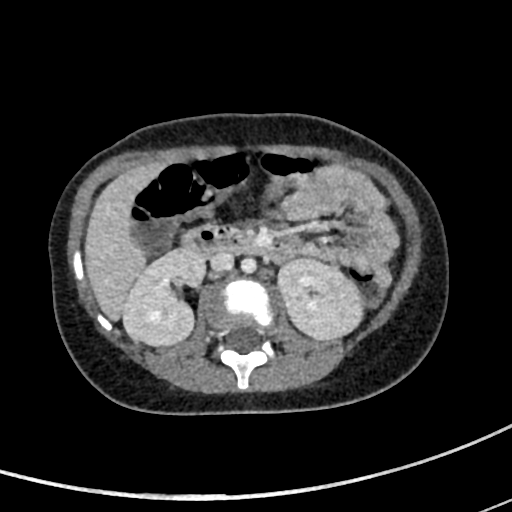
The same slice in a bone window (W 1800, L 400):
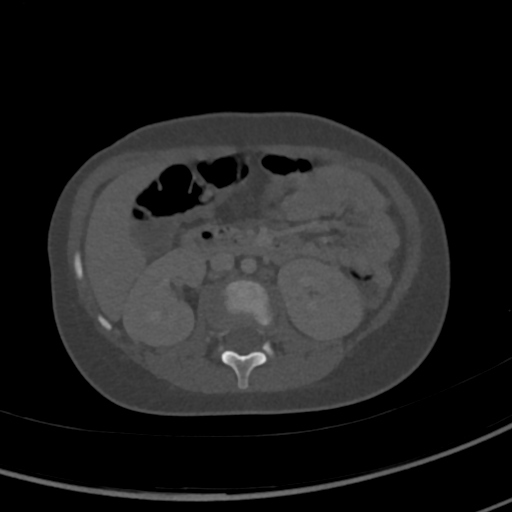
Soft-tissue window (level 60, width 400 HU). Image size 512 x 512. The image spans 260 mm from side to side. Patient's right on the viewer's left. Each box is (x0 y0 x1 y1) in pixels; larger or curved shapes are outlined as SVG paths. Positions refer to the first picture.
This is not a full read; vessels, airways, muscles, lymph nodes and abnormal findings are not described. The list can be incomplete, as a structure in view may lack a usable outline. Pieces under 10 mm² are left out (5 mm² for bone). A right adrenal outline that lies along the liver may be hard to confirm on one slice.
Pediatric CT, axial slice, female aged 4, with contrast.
Structures:
[{"structure": "spinal canal", "location": ["outline M243 327L252 329L256 332L258 336L257 346L247 353H240L233 349H230L226 343V336L231 331Z"]},
{"structure": "liver", "location": ["outline M155 162H165V165L137 192L128 216V239L143 254L144 267L127 291L120 316L115 321L98 304L86 270L85 250L90 217L99 197L116 178L133 168Z"]},
{"structure": "duodenum", "location": ["outline M202 225H230L251 236L254 239L253 242L261 247H269L275 242L287 244L294 250L295 257L279 265H276L268 256L251 253L217 252L210 257H204L184 247L181 243V238L185 233L192 228Z"]},
{"structure": "small intestine", "location": ["outline M327 164H342L367 174L386 196V212L397 224L399 233L398 249L390 261V286L381 285L373 273H360L351 265L335 266L311 257H301L291 244L276 240L279 236L295 234L318 246L359 248L368 239L370 216L347 200L327 215L290 221L284 229L275 230L259 223L242 230L234 225V222L258 217L260 199L272 178L308 175Z"]},
{"structure": "large intestine", "location": ["outline M238 151L249 153L251 171L248 179L218 207L213 216L184 221L175 233L173 245L147 263L144 252L131 242L129 235L131 209L139 192L169 164Z", "outline M255 150H266L292 156L313 157L319 159L323 164L316 167L310 173L294 172L285 176H273L266 173L259 167L254 154Z", "outline M342 266L351 267L361 275L371 274L373 276V280L380 287L385 288V298L377 308L369 309L365 306L364 298L360 290L341 270Z"]},
{"structure": "right kidney", "location": ["outline M180 248L201 257L205 262V274L197 286L189 285L176 276L168 281L169 292L186 303L191 310V331L183 340L167 346L133 339L123 322L124 306L130 290L151 263Z"]},
{"structure": "left kidney", "location": ["outline M301 258L335 268L359 292L363 303L361 320L347 334L334 339H317L299 329L290 319L279 290L278 272L286 264Z"]},
{"structure": "bones", "location": ["(74 252 82 278)", "(98 316 111 329)", "outline M266 342L269 343V346L273 353L272 355L270 356L267 354L266 361L260 365L255 366L251 370L247 377V387H239L238 377L235 371L231 366L224 363L221 359L222 352L224 350H232L240 355H246L253 351L262 352V346Z", "outline M243 280L255 282L264 289L267 295V309L271 317L268 324L262 325L250 313H245L242 311L233 313L228 309L226 304L228 297L226 295L227 288L232 283Z"]},
{"structure": "skin surface", "location": ["outline M221 112H294L319 116L347 126L398 157L433 198L447 242V307L439 333L428 353L395 385L361 401L314 411L165 415L130 409L112 401L91 385L73 362L56 324L48 254L50 224L64 188L91 157L142 127Z"]}]